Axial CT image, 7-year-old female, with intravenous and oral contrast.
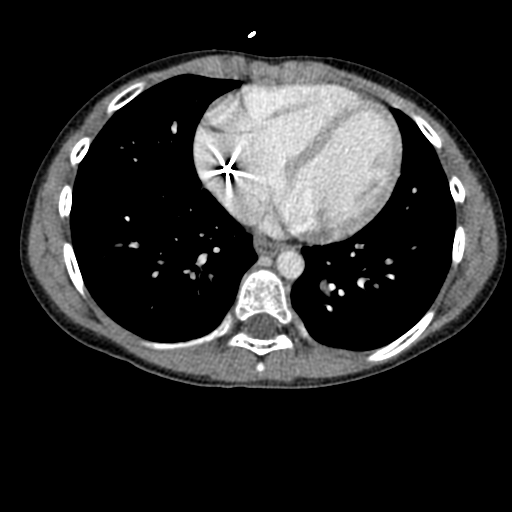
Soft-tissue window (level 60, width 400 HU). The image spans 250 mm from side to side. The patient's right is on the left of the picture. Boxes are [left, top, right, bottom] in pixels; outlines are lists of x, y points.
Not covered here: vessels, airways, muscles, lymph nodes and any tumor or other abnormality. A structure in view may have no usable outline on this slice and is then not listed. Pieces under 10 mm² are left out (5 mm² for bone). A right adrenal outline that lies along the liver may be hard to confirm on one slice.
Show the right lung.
Outline 186,73 240,82 237,88 216,98 208,106 193,137 192,154 201,183 251,235 257,259 241,278 232,306 212,331 186,341 157,342 123,328 93,300 74,253 69,216 78,165 107,120 149,87; area 81.0 cm².
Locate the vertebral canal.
At [248, 313, 275, 337].
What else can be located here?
- Left lung: outline 394,110 401,111 415,123 433,147 447,179 455,209 449,269 428,309 392,341 364,350 326,345 312,337 292,306 292,287 306,263 302,249 346,240 368,224 390,198 401,173 403,153 402,135 with a hole 322,279 333,282 344,294 340,296 336,290 326,296 319,288; area 47.9 cm²
- Heart: outline 274,83 334,84 350,88 382,103 394,119 401,148 397,178 379,209 345,237 308,242 244,229 200,179 193,145 212,103 245,85; area 63.9 cm²
- Esophagus: [253, 236, 279, 256]; area 1.0 cm²
- Bone: [58, 186, 71, 215]; outline 65,244 68,244 71,247 75,257 81,275 81,291 77,289 68,272 63,255 63,247; [70, 138, 89, 163]; outline 133,83 140,83 142,85 140,91 120,107 109,111 108,106 113,99 126,87; outline 228,315 231,317 231,321 226,331 212,339 205,339 223,323; outline 238,334 243,334 249,338 260,340 274,340 278,336 283,335 289,339 291,342 291,346 286,348 273,349 266,353 258,354 246,347 233,345 230,342 232,338; [236, 270, 291, 323]; outline 429,313 432,315 431,319 423,331 412,342 394,355 387,358 381,360 370,359 372,355 401,337; [415, 117, 441, 147]; [450, 177, 465, 201]; [453, 227, 464, 261]
- Body surface (skin): outline 199,50 348,60 403,82 437,106 458,128 485,168 499,199 509,235 509,252 502,273 476,316 453,336 395,367 346,383 300,389 205,387 173,381 92,349 60,328 34,296 20,261 22,218 36,172 70,118 105,86 147,63